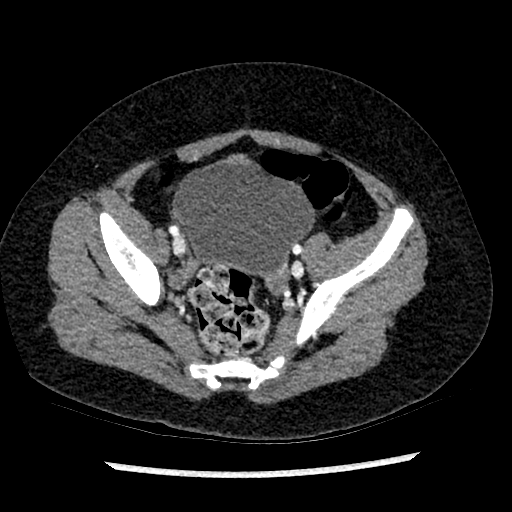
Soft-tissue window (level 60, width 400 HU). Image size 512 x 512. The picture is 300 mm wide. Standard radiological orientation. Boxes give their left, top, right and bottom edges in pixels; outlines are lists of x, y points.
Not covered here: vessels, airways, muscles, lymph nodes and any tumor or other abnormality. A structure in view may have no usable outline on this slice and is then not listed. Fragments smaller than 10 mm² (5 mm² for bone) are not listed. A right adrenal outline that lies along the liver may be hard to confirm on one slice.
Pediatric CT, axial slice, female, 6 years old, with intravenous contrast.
Structures:
Large intestine: left=154, top=166, right=180, bottom=195; outline (264, 147) (327, 156) (345, 165) (351, 176) (352, 194) (343, 217) (337, 221) (324, 220) (296, 181) (283, 179) (265, 170) (258, 160) (258, 152)
Urinary bladder: outline (233, 157) (250, 158) (274, 178) (295, 184) (313, 210) (313, 225) (292, 247) (285, 263) (277, 271) (258, 272) (237, 264) (198, 257) (173, 210) (172, 200) (181, 179) (188, 172)
Rectum: outline (212, 263) (236, 266) (253, 275) (253, 300) (271, 318) (260, 351) (217, 356) (202, 344) (187, 292) (197, 269)
Gonads (ovaries): outline (191, 256) (204, 261) (205, 263) (200, 264) (194, 269) (185, 287) (182, 290) (177, 291) (172, 289) (166, 281) (166, 277) (169, 270) (172, 268) (182, 266); left=261, top=266, right=289, bottom=295
Skeleton: outline (102, 213) (109, 215) (127, 238) (155, 266) (160, 282) (160, 293) (154, 304) (148, 304) (138, 297) (109, 258) (100, 228) (100, 215); outline (278, 357) (283, 357) (284, 359) (282, 365) (276, 369) (278, 374) (274, 377) (264, 379) (254, 389) (248, 386) (251, 381) (249, 377) (237, 375) (220, 376) (217, 374) (214, 377) (220, 383) (220, 385) (217, 388) (211, 388) (207, 384) (207, 380) (204, 377) (193, 377) (189, 368) (192, 364) (213, 365) (224, 361) (246, 358) (256, 367) (265, 370) (271, 364) (271, 362); outline (397, 208) (407, 210) (413, 221) (390, 258) (371, 275) (347, 289) (334, 306) (333, 312) (315, 330) (315, 334) (311, 334) (301, 343) (297, 343) (297, 334) (309, 299) (324, 281) (347, 273) (374, 250) (392, 222)
Outer skin contour: outline (235, 62) (308, 64) (363, 82) (408, 113) (435, 142) (451, 167) (487, 254) (493, 287) (492, 305) (487, 327) (473, 353) (438, 390) (418, 403) (376, 421) (334, 433) (305, 439) (252, 441) (179, 431) (109, 415) (57, 394) (37, 381) (28, 370) (1, 297) (0, 272) (1, 231) (23, 196) (88, 123) (122, 98) (180, 72)